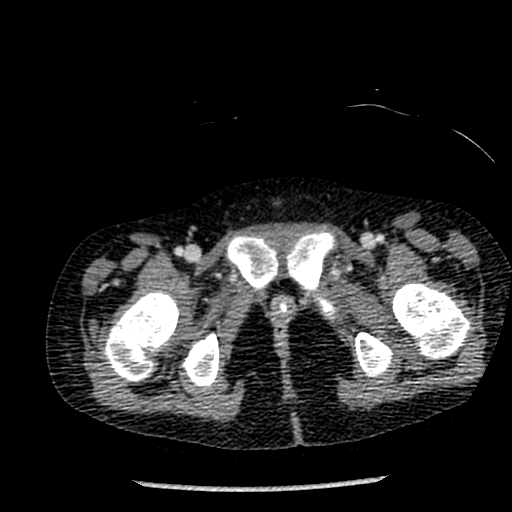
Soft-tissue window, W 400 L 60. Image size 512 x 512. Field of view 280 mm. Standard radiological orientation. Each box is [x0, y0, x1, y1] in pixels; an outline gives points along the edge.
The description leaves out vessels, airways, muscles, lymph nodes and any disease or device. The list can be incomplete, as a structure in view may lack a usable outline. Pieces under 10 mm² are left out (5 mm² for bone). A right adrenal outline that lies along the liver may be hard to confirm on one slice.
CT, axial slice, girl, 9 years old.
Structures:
Upper right femur at outline 151,292 162,292 175,301 177,322 173,331 159,345 154,347 147,345 144,348 143,356 153,363 152,370 145,378 132,381 114,369 106,353 106,344 116,322. The bladder is at [271, 294, 294, 315]. Rectum at [275, 320, 283, 327]. Upper left femur: outline 412,283 449,297 469,322 461,343 447,357 435,359 424,355 420,349 419,340 396,317 393,309 394,297 403,286. Remaining bones at [149, 347, 154, 351]; [183, 333, 219, 385]; [227, 237, 279, 288]; [287, 232, 333, 289]; [319, 298, 333, 312]; [355, 332, 391, 375]. Body surface (skin): outline 293,176 320,178 360,190 451,204 475,217 510,258 510,298 487,364 465,400 426,421 355,443 280,451 224,451 116,429 74,409 60,396 46,361 46,320 58,277 72,252 84,239 108,226 180,208 221,188 253,180.